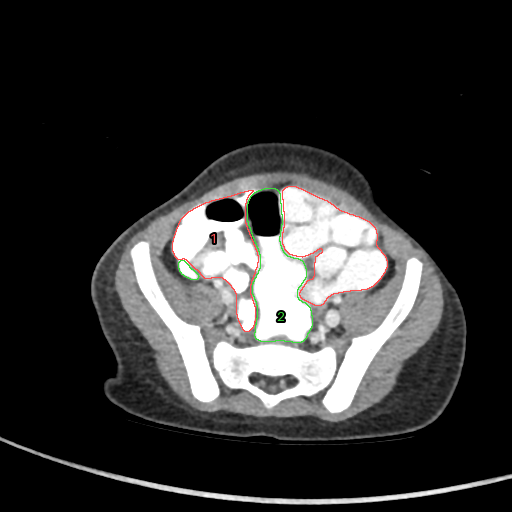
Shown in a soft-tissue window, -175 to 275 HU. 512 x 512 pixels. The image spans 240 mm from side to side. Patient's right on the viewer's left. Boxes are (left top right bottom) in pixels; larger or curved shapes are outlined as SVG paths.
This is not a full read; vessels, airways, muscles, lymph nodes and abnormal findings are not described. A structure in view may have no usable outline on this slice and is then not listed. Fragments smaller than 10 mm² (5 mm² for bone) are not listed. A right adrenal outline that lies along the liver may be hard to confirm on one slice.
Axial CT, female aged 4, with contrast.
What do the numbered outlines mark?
1: small intestine
2: large intestine
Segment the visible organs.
[{"structure": "small intestine", "location": ["outline M248 190L253 191L246 200L245 222L257 251L258 262L250 285L255 321L249 331H244L237 318L236 294L231 286L221 277L204 278L185 259H177L172 251V241L180 219L188 211L205 202Z", "outline M287 186H296L327 200L375 227L376 244L386 257L387 267L373 286L334 293L321 305L300 297V290L314 275L315 256L322 250L320 248L302 257L289 254L284 249L282 190Z"]},
{"structure": "large intestine", "location": ["(178 260 199 279)", "outline M264 188H275L280 193L282 224L279 240L283 251L302 260L306 268V277L297 290V296L310 307L312 326L301 342L260 341L254 336L257 306L252 283L260 267V255L248 225L247 203L254 192Z"]},
{"structure": "bones", "location": ["outline M142 241L149 245L150 261L156 282L173 312L187 324L199 326L209 367L219 391L218 395L209 402L199 400L192 393L184 361L172 332L140 289L131 250Z", "outline M222 341L239 349L262 344H280L309 353L318 352L328 346L335 352V370L328 384L315 393L285 398L267 407L259 397L247 389L230 387L223 381L213 360V351Z with a hole M252 371L270 375L291 373L300 381L291 389L270 395L249 383L247 376Z", "outline M411 258L417 259L422 264L418 291L411 309L369 363L350 404L339 412L329 411L323 399L336 378L345 353L352 344V339L369 334L383 322L399 295L406 264Z"]},
{"structure": "skin surface", "location": ["outline M273 141L317 146L350 162L363 175L384 210L429 254L453 286L465 319L464 360L450 401L428 425L400 435L328 445H298L264 438L230 440L185 433L147 421L121 409L110 399L107 384L113 358L91 295L92 277L101 257L128 227L173 196L213 161L237 148Z"]}]